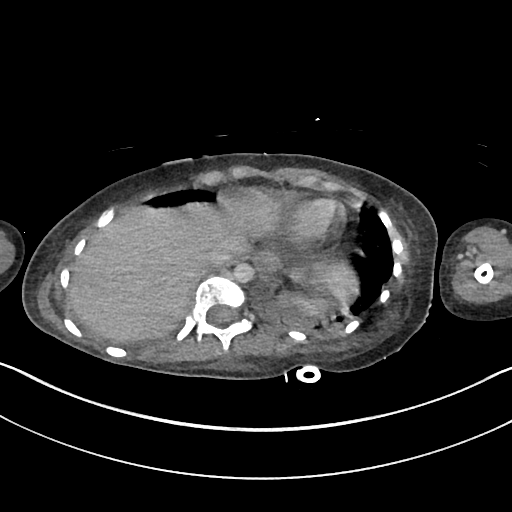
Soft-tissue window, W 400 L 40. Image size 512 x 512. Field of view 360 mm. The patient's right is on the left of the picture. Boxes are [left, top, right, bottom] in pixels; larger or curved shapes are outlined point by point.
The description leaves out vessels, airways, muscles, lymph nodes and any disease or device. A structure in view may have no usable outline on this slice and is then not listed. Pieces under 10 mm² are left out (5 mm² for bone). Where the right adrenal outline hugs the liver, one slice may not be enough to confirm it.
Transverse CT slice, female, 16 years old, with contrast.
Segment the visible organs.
- Vertebral canal: [206, 305, 234, 328]
- Right lung: outline 189,190 199,190 202,192 207,192 212,197 210,199 185,200 181,203 176,203 174,205 170,205 168,203 163,205 156,202 156,200 162,196 177,192 185,192
- Left lung: outline 370,209 376,214 387,233 391,248 391,272 381,283 376,297 367,306 355,312 352,309 356,305 362,306 359,302 362,297 363,285 362,276 356,262 369,257 364,250 366,221 362,219 362,212 363,210
- Heart: outline 312,198 331,198 345,205 348,213 345,232 337,242 331,245 308,248 294,247 290,244 286,235 287,218 298,203
- Esophagus: [254, 252, 279, 276]
- Left breast: [389, 198, 403, 210]
- Liver: outline 239,187 260,188 274,193 280,201 279,223 272,234 253,244 251,253 246,257 235,259 228,254 216,257 212,269 198,282 189,310 175,330 148,340 111,341 95,335 80,322 68,298 68,285 79,257 103,229 139,206 169,209 188,203 216,204 218,192
- Spleen: [326, 261, 359, 304]
- Left kidney: outline 284,289 296,292 311,300 321,310 321,314 317,317 311,318 297,309 282,307 277,295 280,291
- Bone: [60, 270, 69, 286]; [65, 319, 80, 336]; [75, 240, 84, 254]; [98, 211, 112, 226]; [107, 347, 125, 356]; outline 213,277 225,278 234,283 242,292 243,300 237,306 222,302 211,305 205,312 205,321 221,330 243,319 250,324 249,329 234,335 229,340 226,349 214,333 203,332 198,339 199,323 197,321 184,337 180,340 177,338 185,325 186,318 188,316 194,317 193,311 197,302 196,292 198,288 203,282; [289, 331, 305, 340]; [346, 321, 358, 332]; [380, 212, 391, 226]; [380, 290, 389, 301]; [393, 240, 402, 253]; [394, 263, 401, 275]; [474, 263, 493, 283]
- Body surface (skin): outline 238,152 305,154 363,168 402,187 426,208 439,238 434,254 431,308 422,325 398,350 372,365 353,371 333,372 318,363 303,363 291,368 286,375 265,379 167,375 111,363 63,343 30,320 17,282 0,287 1,221 13,226 31,249 69,212 117,180 170,160; outline 483,218 511,223 511,318 508,319 466,319 445,307 441,297 440,258 447,240 464,224